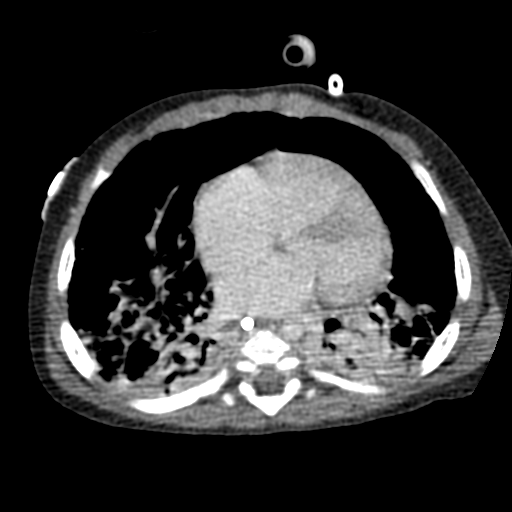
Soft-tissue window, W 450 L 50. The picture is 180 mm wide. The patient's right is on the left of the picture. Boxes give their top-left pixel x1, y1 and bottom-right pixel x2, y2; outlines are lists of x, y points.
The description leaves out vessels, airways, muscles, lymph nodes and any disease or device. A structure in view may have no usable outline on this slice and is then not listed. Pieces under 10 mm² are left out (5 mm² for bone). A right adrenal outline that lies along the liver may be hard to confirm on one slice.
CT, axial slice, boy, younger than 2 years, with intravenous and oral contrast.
Outlined structures:
The right lung is at outline [250, 112, 272, 112, 281, 117, 281, 144, 216, 174, 199, 186, 192, 201, 187, 233, 180, 234, 176, 240, 179, 247, 191, 246, 191, 258, 187, 263, 196, 262, 203, 273, 205, 283, 199, 293, 189, 291, 185, 295, 187, 305, 177, 313, 171, 315, 163, 309, 170, 296, 167, 283, 174, 277, 174, 272, 159, 255, 154, 235, 150, 232, 145, 236, 145, 243, 155, 261, 148, 274, 153, 296, 145, 301, 138, 291, 133, 291, 133, 279, 125, 280, 122, 287, 114, 283, 110, 290, 118, 301, 105, 317, 105, 330, 95, 334, 76, 328, 70, 319, 69, 309, 76, 240, 86, 210, 101, 185, 142, 142, 164, 132]; x1=123 y1=312 x2=136 y2=325; x1=125 y1=340 x2=153 y2=376. The heart is at outline [275, 152, 308, 154, 339, 166, 357, 182, 384, 221, 391, 243, 390, 269, 382, 285, 364, 301, 322, 313, 274, 316, 238, 308, 215, 291, 196, 236, 196, 209, 200, 195, 218, 176]. Esophagus: x1=234 y1=314 x2=261 y2=333. Spinal canal at x1=255 y1=366 x2=280 y2=390. Left lung: outline [284, 117, 331, 118, 356, 126, 384, 142, 409, 168, 437, 209, 453, 256, 455, 295, 440, 330, 436, 330, 430, 320, 430, 315, 436, 312, 430, 303, 410, 302, 390, 288, 394, 278, 395, 250, 392, 231, 364, 186, 332, 159, 283, 149]; x1=413 y1=318 x2=428 y2=335. Bones: x1=57 y1=238 x2=74 y2=291; outline [63, 322, 67, 322, 73, 329, 78, 338, 82, 342, 88, 355, 96, 365, 96, 369, 92, 372, 89, 377, 84, 376, 75, 367, 63, 347, 60, 338, 60, 329]; x1=94 y1=169 x2=107 y2=185; outline [223, 369, 226, 370, 226, 378, 219, 388, 213, 393, 199, 397, 188, 405, 163, 413, 146, 412, 132, 405, 132, 402, 136, 400, 158, 398, 161, 394, 168, 397, 172, 394, 197, 386, 215, 377]; x1=224 y1=395 x2=231 y2=403; outline [260, 330, 270, 331, 289, 345, 289, 349, 278, 358, 279, 361, 285, 357, 295, 357, 299, 362, 288, 370, 279, 370, 274, 363, 258, 364, 256, 366, 258, 371, 255, 373, 238, 369, 236, 364, 239, 361, 247, 361, 249, 359, 242, 353, 241, 348, 250, 338, 250, 332, 253, 331, 255, 333]; outline [293, 378, 296, 378, 299, 381, 300, 386, 291, 398, 272, 415, 267, 414, 253, 404, 239, 389, 240, 384, 244, 381, 251, 386, 256, 396, 261, 397, 280, 395, 284, 392, 286, 384]; x1=306 y1=389 x2=315 y2=398; x1=312 y1=370 x2=380 y2=393; outline [414, 164, 418, 164, 428, 173, 443, 202, 445, 212, 441, 211, 416, 174, 413, 167]; outline [455, 321, 459, 324, 458, 334, 451, 349, 436, 367, 427, 373, 422, 374, 422, 361, 433, 345, 435, 339, 449, 324]; x1=454 y1=246 x2=471 y2=299. The skin surface is at outline [287, 83, 314, 84, 334, 94, 362, 92, 398, 106, 431, 128, 448, 145, 489, 203, 510, 241, 511, 270, 499, 332, 472, 391, 464, 397, 435, 401, 413, 411, 355, 425, 261, 435, 194, 435, 115, 427, 84, 417, 58, 403, 44, 388, 32, 361, 28, 337, 28, 292, 42, 228, 42, 212, 58, 189, 67, 164, 112, 125, 162, 98, 194, 90, 254, 88].